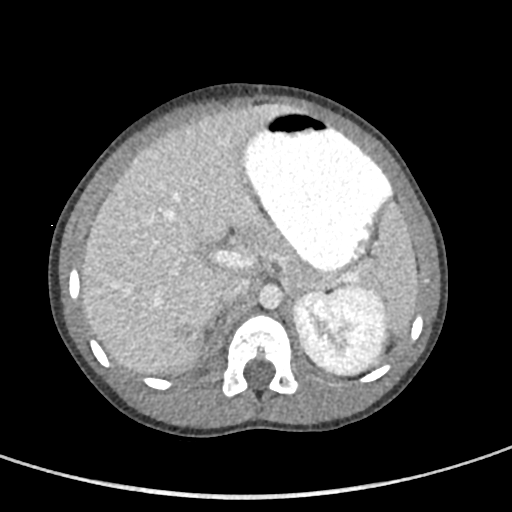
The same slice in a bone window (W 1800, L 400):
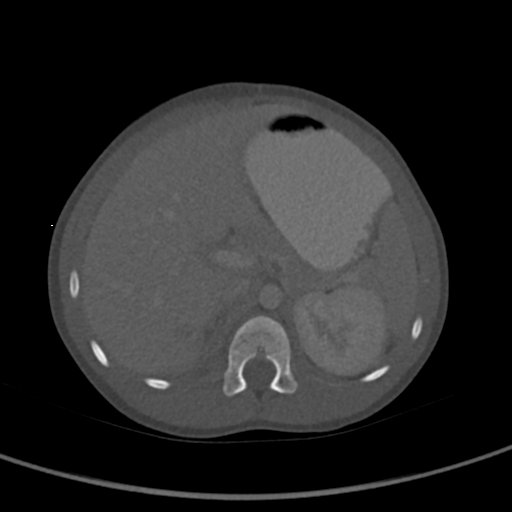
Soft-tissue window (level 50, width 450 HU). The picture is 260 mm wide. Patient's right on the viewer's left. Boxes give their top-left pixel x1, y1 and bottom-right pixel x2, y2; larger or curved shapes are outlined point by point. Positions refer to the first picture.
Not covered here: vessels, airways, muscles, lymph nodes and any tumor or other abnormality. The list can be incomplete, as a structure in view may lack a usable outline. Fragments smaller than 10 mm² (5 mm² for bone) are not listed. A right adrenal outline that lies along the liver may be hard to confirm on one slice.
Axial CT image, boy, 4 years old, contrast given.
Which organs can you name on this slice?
Liver, stomach, pancreas, vertebral canal, left kidney and spleen.
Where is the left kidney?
Outline [345, 285, 364, 286, 380, 295, 387, 312, 388, 337, 381, 356, 371, 367, 356, 375, 342, 376, 322, 369, 303, 350, 292, 320, 292, 305, 306, 294].
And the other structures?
Liver: outline [264, 103, 301, 108, 270, 114, 251, 131, 238, 152, 243, 176, 270, 225, 223, 235, 203, 247, 198, 254, 203, 263, 248, 279, 251, 287, 235, 300, 222, 301, 208, 315, 199, 355, 189, 371, 146, 375, 128, 369, 103, 349, 82, 310, 82, 260, 86, 239, 96, 216, 128, 165, 155, 140, 200, 116]
Stomach: outline [285, 111, 312, 114, 346, 134, 378, 163, 393, 188, 394, 197, 379, 214, 365, 253, 343, 271, 319, 271, 295, 253, 259, 203, 242, 169, 240, 154, 248, 137, 269, 117]
Pancreas: outline [254, 229, 271, 229, 276, 231, 305, 265, 317, 272, 329, 274, 329, 278, 323, 287, 304, 293, 289, 290, 282, 279, 280, 266, 276, 261, 257, 255, 242, 246, 241, 238, 243, 235, 248, 230]
Vertebral canal: x1=243 y1=358 x2=275 y2=389
Spleen: outline [392, 201, 398, 206, 405, 221, 418, 272, 413, 318, 408, 329, 395, 338, 390, 336, 388, 309, 383, 297, 377, 290, 360, 283, 357, 270, 360, 261, 371, 250, 378, 236, 381, 214]
Bone: x1=69 y1=270 x2=79 y2=298; x1=90 y1=340 x2=109 y2=366; x1=144 y1=378 x2=170 y2=389; outline [260, 315, 278, 322, 284, 329, 289, 341, 290, 369, 297, 387, 292, 393, 280, 393, 269, 387, 276, 369, 273, 363, 266, 359, 264, 349, 258, 345, 255, 356, 249, 359, 243, 368, 242, 375, 246, 381, 246, 388, 228, 396, 222, 388, 224, 373, 228, 367, 230, 344, 236, 331, 246, 321]; x1=361 y1=365 x2=389 y2=382; x1=411 y1=316 x2=422 y2=339
Body surface (skin): outline [235, 82, 277, 84, 308, 90, 345, 106, 363, 118, 399, 153, 441, 232, 447, 262, 447, 304, 433, 348, 398, 395, 377, 411, 342, 427, 311, 432, 254, 429, 216, 437, 184, 437, 152, 429, 126, 416, 98, 391, 69, 352, 54, 321, 48, 288, 52, 237, 66, 202, 89, 168, 124, 129, 160, 104, 192, 90]